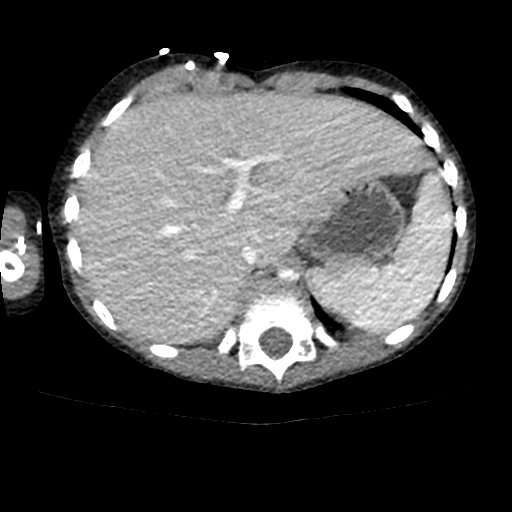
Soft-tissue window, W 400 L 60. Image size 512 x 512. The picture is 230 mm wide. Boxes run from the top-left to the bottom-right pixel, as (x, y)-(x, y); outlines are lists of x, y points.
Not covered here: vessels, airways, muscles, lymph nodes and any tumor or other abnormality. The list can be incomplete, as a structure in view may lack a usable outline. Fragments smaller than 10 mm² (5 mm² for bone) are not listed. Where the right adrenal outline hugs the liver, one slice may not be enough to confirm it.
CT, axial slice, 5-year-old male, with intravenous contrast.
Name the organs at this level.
Liver, vertebral canal, stomach, spleen and left lung.
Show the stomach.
Outline (364, 180) (383, 183) (401, 206) (403, 224) (393, 247) (377, 258) (356, 264) (331, 263) (308, 254) (302, 245) (305, 232) (338, 193).
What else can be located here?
- Liver: outline (258, 92) (342, 98) (373, 108) (411, 134) (431, 155) (435, 166) (412, 174) (361, 179) (336, 192) (283, 254) (265, 267) (252, 267) (247, 272) (230, 318) (214, 334) (187, 343) (165, 343) (137, 335) (106, 307) (84, 267) (79, 222) (83, 189) (92, 160) (112, 126) (142, 104) (165, 97) (219, 99)
- Vertebral canal: outline (271, 328) (279, 328) (284, 330) (289, 334) (291, 338) (291, 345) (289, 350) (280, 357) (270, 357) (266, 355) (259, 346) (259, 338) (261, 334)
- Spleen: outline (429, 172) (437, 174) (443, 184) (450, 216) (450, 237) (443, 273) (434, 293) (418, 313) (390, 331) (366, 331) (334, 312) (319, 298) (310, 283) (308, 271) (318, 267) (368, 265) (380, 268) (387, 265) (408, 227) (420, 183)
- Left lung: outline (352, 89) (368, 92) (370, 94) (380, 96) (388, 100) (406, 115) (411, 121) (414, 128) (410, 127) (401, 119) (389, 113) (379, 105) (353, 94) (350, 91)
- Bone: outline (4, 250) (7, 251) (14, 258) (18, 259) (24, 265) (23, 273) (13, 281) (7, 281) (2, 276) (0, 257) (1, 252); (64, 195)-(79, 221); (67, 238)-(81, 271); (72, 149)-(90, 177); (93, 299)-(116, 329); (103, 97)-(131, 125); (150, 344)-(177, 357); (219, 328)-(235, 353); outline (262, 295) (267, 298) (271, 296) (294, 298) (313, 330) (311, 341) (315, 356) (305, 361) (294, 361) (285, 369) (280, 379) (260, 363) (249, 364) (242, 369) (239, 362) (240, 326) (246, 321) (250, 306) (257, 303) (255, 300) (261, 300) with a hole (273, 325) (284, 328) (291, 334) (293, 340) (289, 351) (276, 360) (268, 357) (258, 343) (259, 335); (316, 326)-(335, 346); (386, 324)-(413, 344); (393, 95)-(412, 112); (422, 124)-(439, 150); (438, 269)-(456, 301); (440, 160)-(457, 186); (455, 207)-(465, 236)
- Body surface (skin): outline (169, 51) (214, 55) (223, 63) (230, 60) (251, 68) (307, 60) (354, 62) (394, 76) (417, 95) (457, 149) (467, 171) (475, 203) (475, 240) (467, 277) (453, 306) (422, 341) (376, 367) (299, 391) (270, 393) (195, 382) (137, 361) (104, 339) (84, 319) (53, 278) (39, 302) (29, 311) (14, 312) (1, 301) (1, 208) (15, 194) (40, 193) (46, 188) (78, 118) (110, 80) (145, 58)